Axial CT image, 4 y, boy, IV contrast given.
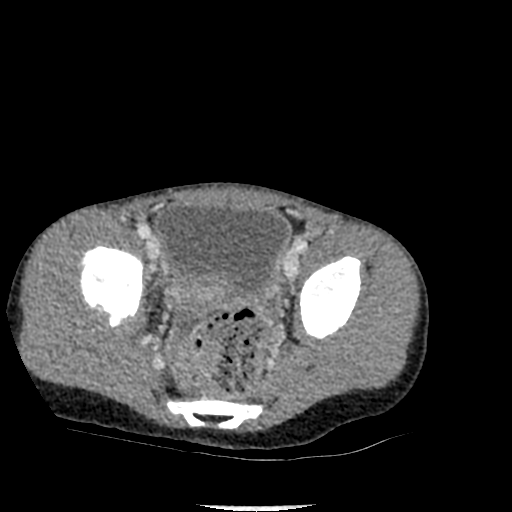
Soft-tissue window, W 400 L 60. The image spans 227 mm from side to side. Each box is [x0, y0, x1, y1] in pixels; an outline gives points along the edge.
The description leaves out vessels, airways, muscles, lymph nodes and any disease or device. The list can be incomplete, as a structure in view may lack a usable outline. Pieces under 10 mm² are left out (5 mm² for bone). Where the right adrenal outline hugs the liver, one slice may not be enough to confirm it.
On this slice:
[{"structure": "small bowel", "location": ["outline 171,285 181,287 220,287 239,298 215,309 192,326 180,327 175,321 175,307 169,290", "[260, 291, 279, 317]"], "area": "area 4.4 cm²"},
{"structure": "bladder", "location": ["outline 171,202 260,205 284,216 290,226 290,236 281,251 272,288 262,295 245,297 222,285 188,286 173,280 166,268 155,230 158,212"], "area": "area 20.2 cm²"},
{"structure": "rectum", "location": ["outline 238,303 256,308 271,323 262,378 256,390 245,397 230,399 203,387 179,387 173,377 173,359 178,346 209,315"], "area": "area 13.8 cm²"},
{"structure": "bone", "location": ["outline 99,246 126,252 138,259 141,264 141,295 137,309 115,325 110,323 108,313 98,306 90,305 82,292 83,258 88,251", "outline 202,399 220,400 237,404 258,406 261,410 255,417 248,418 235,427 223,427 221,424 228,419 226,415 199,413 195,416 199,420 200,424 192,425 181,414 172,412 168,406 171,402 191,402", "outline 346,256 353,257 359,262 359,292 355,304 347,320 336,330 323,337 311,335 304,327 300,312 300,294 303,286 317,270"]},
{"structure": "body surface (skin)", "location": ["outline 202,182 256,184 295,194 366,220 403,245 415,261 425,285 428,336 419,375 397,404 382,413 345,424 310,443 271,451 227,450 147,437 72,421 52,408 21,356 8,317 8,295 24,253 47,226 78,208 159,188"]}]